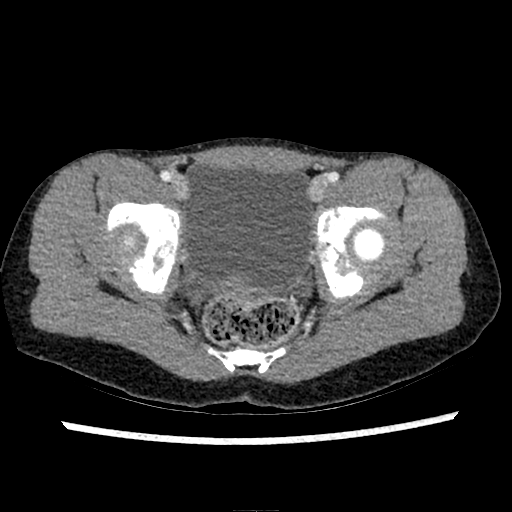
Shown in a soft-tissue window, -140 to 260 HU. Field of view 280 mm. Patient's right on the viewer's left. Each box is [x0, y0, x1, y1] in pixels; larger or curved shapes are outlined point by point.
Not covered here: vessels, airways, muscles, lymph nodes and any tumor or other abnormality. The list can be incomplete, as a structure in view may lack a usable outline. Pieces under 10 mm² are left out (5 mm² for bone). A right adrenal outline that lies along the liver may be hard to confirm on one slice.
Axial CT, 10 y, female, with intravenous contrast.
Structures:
Bladder: outline 197,160 234,168 301,170 308,176 305,194 314,211 312,246 307,266 295,281 276,289 255,287 235,279 207,284 188,269 182,252 180,209 191,195 185,170; area 43.9 cm²
Rectum: outline 228,291 287,296 300,310 299,324 286,341 272,348 215,343 203,331 203,310 210,298; area 14.3 cm²
Uterus with cervix: outline 230,280 233,280 244,286 264,291 240,291 237,289 225,289 212,293 212,286 223,284; area 1.0 cm²
Gonad: outline 308,274 310,274 313,278 313,287 309,294 303,295 295,293 275,292 275,290 282,289 294,284; area 1.3 cm²
Head of the right femur: [118, 229, 142, 252]; area 1.4 cm²
Head of the left femur: [353, 227, 385, 260]; area 2.6 cm²
Remaining bones: outline 123,202 157,203 173,210 178,215 179,227 174,260 163,290 159,293 142,290 130,271 134,262 144,255 148,242 148,238 140,227 136,223 127,222 111,229 108,228 108,215 111,209; outline 280,348 283,348 285,352 282,355 275,358 263,372 260,372 258,370 260,366 258,363 242,365 235,364 233,370 230,371 218,357 208,351 212,349 217,352 222,358 224,358 225,352 231,352 237,349 255,350 266,354 278,350; outline 343,206 373,208 382,216 374,219 365,217 357,221 344,238 345,251 337,253 338,257 335,262 337,270 343,276 355,271 363,280 363,283 356,293 336,297 331,292 326,280 320,256 330,244 328,242 320,243 317,228 318,219 322,213 331,209 335,211
Body surface (skin): outline 234,137 276,138 346,152 390,152 422,162 447,177 474,209 499,277 499,304 480,336 463,352 417,377 357,399 308,410 241,404 182,407 148,401 26,354 16,342 1,298 0,263 1,253 16,221 37,186 65,164 99,150 162,150